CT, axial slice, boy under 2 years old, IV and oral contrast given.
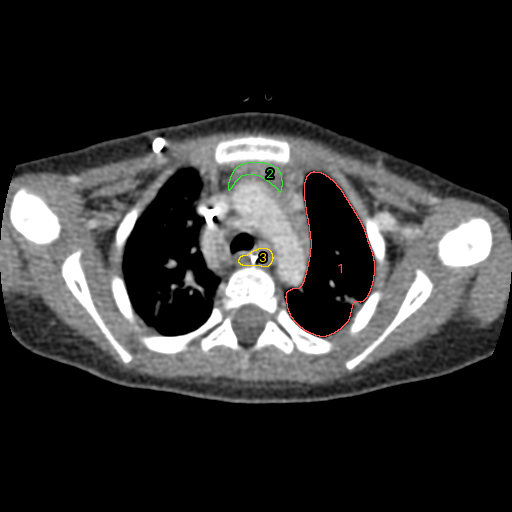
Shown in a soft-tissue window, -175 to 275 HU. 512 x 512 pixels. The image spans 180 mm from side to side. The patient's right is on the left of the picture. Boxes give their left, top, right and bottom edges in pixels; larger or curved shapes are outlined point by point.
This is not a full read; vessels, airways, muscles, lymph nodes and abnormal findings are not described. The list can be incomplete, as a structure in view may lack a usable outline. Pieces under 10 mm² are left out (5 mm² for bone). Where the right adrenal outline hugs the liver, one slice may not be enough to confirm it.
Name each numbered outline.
1: left lung
2: thymus
3: esophagus
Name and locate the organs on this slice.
- Right lung: outline (187, 169) (194, 170) (200, 182) (190, 202) (190, 210) (199, 219) (199, 227) (189, 253) (200, 254) (205, 268) (217, 279) (217, 284) (207, 318) (190, 331) (168, 335) (149, 324) (134, 307) (124, 274) (124, 254) (136, 223) (160, 190) (178, 172) with a hole (189, 267) (204, 287) (204, 293) (195, 292) (189, 296) (175, 292) (169, 304) (169, 285) (179, 280); about 11.5 cm² on this slice
- Thymus: outline (247, 162) (264, 162) (277, 167) (281, 174) (281, 191) (278, 191) (273, 185) (262, 177) (254, 174) (242, 175) (228, 190) (228, 182) (233, 170) (240, 164); about 1.1 cm² on this slice
- Spinal canal: outline (249, 303) (259, 306) (266, 314) (265, 325) (253, 343) (239, 341) (231, 325) (231, 318) (233, 313) (239, 307)
- Esophagus: left=238, top=248, right=273, bottom=266
- Left lung: outline (313, 171) (325, 174) (341, 189) (364, 228) (374, 260) (373, 281) (367, 297) (363, 301) (355, 301) (348, 321) (326, 336) (315, 335) (300, 327) (290, 316) (285, 297) (288, 290) (302, 284) (308, 265) (311, 240) (304, 182); about 11.2 cm² on this slice
- Skeleton: outline (21, 189) (40, 198) (56, 216) (59, 224) (59, 231) (57, 236) (51, 241) (37, 244) (26, 238) (13, 225) (10, 218) (11, 207) (15, 195); outline (78, 251) (80, 252) (79, 264) (86, 281) (93, 306) (112, 337) (131, 357) (127, 362) (122, 359) (89, 312) (72, 293) (62, 275) (62, 266) (64, 262) (69, 256); left=112, top=278, right=132, bottom=320; left=116, top=210, right=137, bottom=246; outline (216, 308) (219, 310) (221, 314) (220, 321) (191, 338) (185, 344) (185, 347) (183, 349) (175, 353) (164, 353) (150, 349) (143, 341) (144, 338) (159, 336) (177, 337) (192, 333) (207, 322) (212, 315) (214, 309); left=201, top=318, right=237, bottom=351; outline (248, 137) (261, 137) (285, 142) (289, 147) (288, 160) (281, 162) (275, 160) (246, 159) (221, 163) (216, 160) (216, 148) (221, 142); outline (251, 267) (263, 271) (269, 276) (273, 283) (273, 296) (276, 299) (276, 308) (272, 312) (252, 302) (243, 303) (237, 307) (226, 307) (225, 301) (230, 298) (226, 294) (225, 289) (231, 277) (236, 272); outline (282, 310) (285, 311) (289, 318) (304, 332) (328, 342) (330, 344) (329, 350) (323, 353) (307, 353) (300, 350) (295, 343) (293, 344) (292, 350) (289, 353) (286, 353) (273, 344) (266, 344) (256, 347) (258, 339) (269, 321) (273, 322) (290, 340) (292, 339) (288, 331) (278, 321) (278, 315); outline (418, 270) (420, 270) (430, 281) (432, 285) (430, 294) (417, 309) (387, 334) (364, 358) (352, 368) (348, 368) (346, 365) (347, 362) (360, 355) (376, 341) (391, 324) (397, 315) (411, 285) (415, 281); left=351, top=292, right=379, bottom=333; left=366, top=220, right=384, bottom=260; outline (476, 218) (484, 220) (489, 226) (491, 234) (489, 253) (484, 259) (471, 265) (457, 267) (446, 265) (439, 255) (439, 242) (449, 231) (457, 228) (462, 223) (466, 223) (471, 219)
- Outer skin contour: outline (242, 111) (277, 112) (315, 122) (424, 166) (510, 210) (507, 216) (511, 239) (511, 282) (507, 300) (510, 310) (490, 349) (477, 361) (450, 373) (360, 395) (314, 402) (250, 404) (113, 383) (43, 357) (24, 345) (1, 310) (4, 300) (0, 282) (0, 229) (5, 206) (1, 205) (1, 200) (17, 173) (34, 160) (103, 140)